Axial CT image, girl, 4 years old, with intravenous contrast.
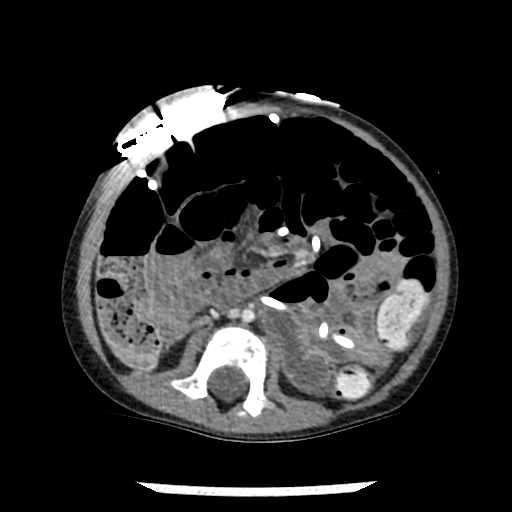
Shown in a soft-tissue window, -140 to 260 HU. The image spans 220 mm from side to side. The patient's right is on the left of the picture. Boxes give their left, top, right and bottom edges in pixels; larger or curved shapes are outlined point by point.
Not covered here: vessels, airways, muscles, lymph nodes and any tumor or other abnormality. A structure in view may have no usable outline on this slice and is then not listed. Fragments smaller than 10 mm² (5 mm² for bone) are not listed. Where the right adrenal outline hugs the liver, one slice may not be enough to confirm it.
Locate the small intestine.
Outline (256, 114) (266, 115) (278, 126) (279, 169) (293, 189) (310, 192) (338, 174) (334, 166) (316, 158) (305, 143) (310, 116) (321, 114) (362, 136) (393, 160) (421, 194) (431, 219) (435, 237) (433, 253) (410, 256) (396, 284) (377, 303) (373, 312) (375, 334) (385, 347) (395, 353) (394, 359) (380, 378) (360, 361) (343, 361) (331, 373) (328, 397) (309, 395) (287, 379) (282, 371) (279, 352) (259, 325) (256, 306) (251, 300) (221, 311) (206, 309) (191, 331) (164, 351) (159, 329) (147, 318) (152, 297) (146, 259) (168, 218) (157, 183) (148, 176) (145, 164) (170, 145) (208, 126).
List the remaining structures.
- Large intestine: outline (135, 174) (147, 178) (148, 186) (158, 193) (166, 216) (145, 258) (150, 297) (145, 318) (157, 329) (161, 340) (157, 363) (151, 371) (133, 369) (113, 353) (100, 329) (94, 297) (97, 249) (106, 213) (117, 194); outline (291, 117) (307, 118) (304, 137) (306, 148) (315, 159) (331, 166) (336, 172) (332, 178) (308, 191) (302, 191) (293, 187) (281, 168) (280, 128) (282, 121); outline (346, 362) (356, 362) (362, 364) (372, 372) (376, 379) (375, 385) (368, 393) (359, 399) (352, 401) (345, 401) (337, 398) (331, 389) (331, 382) (334, 373) (342, 364); outline (422, 254) (431, 255) (436, 265) (436, 284) (415, 337) (403, 351) (397, 351) (387, 346) (378, 336) (375, 327) (376, 311) (380, 302) (398, 285) (406, 263) (411, 258)
- Skeleton: outline (228, 327) (247, 330) (264, 346) (265, 374) (262, 391) (265, 403) (255, 416) (243, 407) (250, 390) (250, 381) (236, 361) (221, 365) (211, 371) (206, 381) (207, 394) (204, 397) (193, 399) (171, 383) (174, 380) (190, 377) (199, 365) (214, 334)
- Outer skin contour: outline (200, 86) (236, 97) (289, 92) (323, 100) (382, 133) (406, 156) (431, 190) (455, 247) (458, 273) (455, 308) (445, 340) (429, 371) (412, 396) (391, 414) (356, 427) (302, 440) (269, 443) (227, 441) (157, 423) (127, 410) (106, 396) (80, 366) (66, 335) (61, 308) (64, 263) (80, 213) (92, 188) (116, 159) (122, 134) (129, 122) (163, 98)